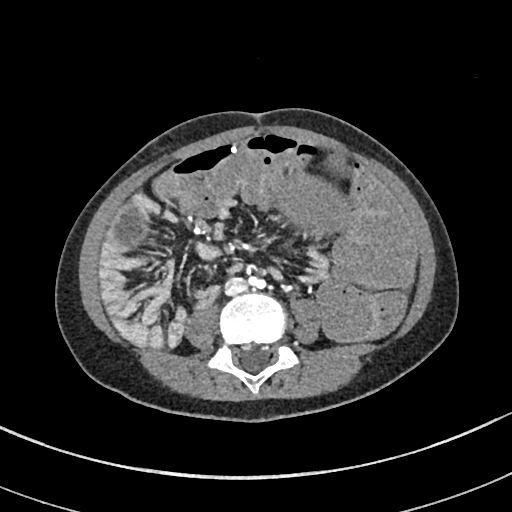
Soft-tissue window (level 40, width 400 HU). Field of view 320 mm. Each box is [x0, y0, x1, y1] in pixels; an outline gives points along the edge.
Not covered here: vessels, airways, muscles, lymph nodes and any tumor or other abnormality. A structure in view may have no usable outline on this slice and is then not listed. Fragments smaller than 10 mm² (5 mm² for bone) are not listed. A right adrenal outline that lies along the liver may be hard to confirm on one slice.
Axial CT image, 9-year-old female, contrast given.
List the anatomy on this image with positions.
- Small intestine: outline 137,193 147,195 167,211 192,223 201,218 211,227 220,222 225,228 225,238 215,240 200,227 191,229 183,222 174,222 156,214 151,216 151,226 138,248 148,261 125,275 125,285 129,290 138,290 165,282 166,262 174,259 171,294 160,309 159,326 167,330 180,305 184,307 187,319 180,342 171,349 144,348 126,341 110,322 100,296 98,261 104,234 117,209; outline 215,284 220,286 219,295 215,301 203,309 194,310 193,308 196,300 193,296 193,291 195,288 197,287 201,291 203,291; outline 196,242 216,246 219,249 219,253 210,259 204,259 199,255 196,249; [220, 199, 237, 219]; [226, 262, 242, 273]; [270, 265, 283, 282]; [277, 237, 294, 253]; outline 309,245 315,248 325,257 329,266 328,278 313,284 307,284 299,278 299,276 301,276 306,270 308,264 308,258 305,253 305,250; about 41.8 cm² on this slice
- Large intestine: outline 258,134 288,136 349,156 376,174 405,210 416,238 417,259 407,309 391,334 371,341 338,342 327,338 322,330 316,293 332,277 332,243 348,218 348,202 334,184 319,175 295,172 277,181 274,185 276,207 267,211 248,205 237,193 231,194 217,214 211,217 181,213 174,202 168,199 160,201 156,197 152,182 176,163 199,152; about 86.6 cm² on this slice
- Stomach: outline 294,175 308,175 321,179 341,194 345,202 345,220 337,229 319,231 304,227 295,222 284,211 278,200 276,186; about 11.7 cm² on this slice
- Skeleton: outline 224,346 227,347 231,352 232,364 238,369 253,376 257,375 267,367 273,365 278,360 280,355 278,349 282,346 290,349 296,357 297,362 291,367 275,371 260,384 255,393 241,379 232,373 223,371 216,367 210,367 208,365 218,350; outline 254,293 267,296 279,304 284,316 280,337 268,343 257,343 253,340 242,343 227,343 220,327 222,311 237,296
- Outer skin contour: outline 282,108 315,110 355,126 383,145 422,185 443,221 455,259 459,300 451,330 418,365 382,389 332,409 265,423 220,421 167,413 104,387 76,361 56,317 54,292 58,264 78,216 122,165 166,130 205,114 264,112